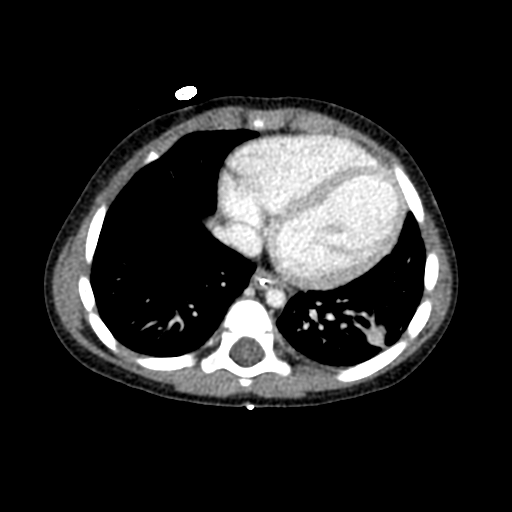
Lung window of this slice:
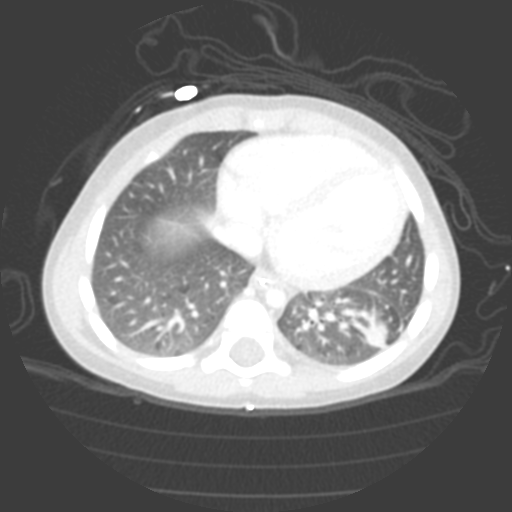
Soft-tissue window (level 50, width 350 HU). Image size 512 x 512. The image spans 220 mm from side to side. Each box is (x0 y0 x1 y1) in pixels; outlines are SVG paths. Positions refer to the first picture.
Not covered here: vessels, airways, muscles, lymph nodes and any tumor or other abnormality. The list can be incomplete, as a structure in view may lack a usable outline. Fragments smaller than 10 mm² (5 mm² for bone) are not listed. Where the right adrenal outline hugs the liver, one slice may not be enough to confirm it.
Axial CT image, 2 y, male, contrast-enhanced.
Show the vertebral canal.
At (232 337 261 364).
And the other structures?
Right lung: outline M220 130H246L252 135L234 145L217 168L213 206L207 210L198 209L190 221L161 219L159 225L165 238L171 241L196 237V229L202 230L237 253L254 269L247 284L229 302L217 326L197 346L178 355L171 351L172 342L159 352L139 351L123 343L110 330L102 318L92 288L94 256L104 220L119 194L143 168L160 159L189 134Z with a hole M186 298L196 306L199 314L196 318L189 315Z with a hole M175 308L186 321V329L180 334L175 326L157 341L158 332L153 326L130 335L150 319L170 317Z
Left lung: outline M309 292H318L320 297L313 299L312 306L302 305L300 307L306 311L307 317L295 329V334L314 329L317 338L321 340L323 345L329 340L320 333L326 328L325 323L334 322L337 324V329L348 337L350 335L348 329L351 326L356 328L363 335L361 340L377 350L366 359L354 363H329L297 349L280 330L278 319L295 296L305 295Z; outline M410 214L417 225L423 245V282L411 318L406 325L401 323L397 328L398 337L393 342L386 340L388 328L378 318L375 307L369 310L342 307L339 315L333 309L321 313L320 309L328 304L330 298L336 306L350 303L348 297L332 296L333 293L361 278L392 254Z
Heart: outline M286 133L332 134L361 144L385 163L405 202L403 220L390 249L357 276L333 287L316 289L295 285L274 269L263 250L254 258L248 257L218 238L212 229L218 211L220 170L227 156L254 138Z
Esophagus: (252 268 283 289)
Bone: (79 277 94 310); (86 207 104 261); (89 313 115 349); (138 355 192 370); (146 153 157 161); outline M244 300L257 302L266 312L271 329L265 332L272 335L273 354L277 360L288 366L287 374L265 371L247 377L246 379L250 382L247 385H242L240 375L223 367L210 372L203 370L202 361L220 347L223 333L230 331L224 324L230 310L236 303Z with a hole M243 335L254 337L266 353L263 360L248 368L238 366L228 356L231 345Z; (254 119 263 127); outline M400 342L405 343L402 350L390 362L373 373L362 378L350 381H344L338 378L344 371L370 360Z; outline M396 168H399L405 175L419 198L423 212L421 221L417 219L405 199L402 189L396 177Z; (408 301 430 337); (425 254 438 289)
Body surface (skin): outline M232 95L307 97L353 110L396 138L423 173L455 253L457 297L441 338L425 359L400 381L372 393L320 405L256 408L252 404L246 407L197 404L161 397L100 375L79 362L56 335L44 300L45 267L62 224L96 169L121 140L149 120L190 105Z